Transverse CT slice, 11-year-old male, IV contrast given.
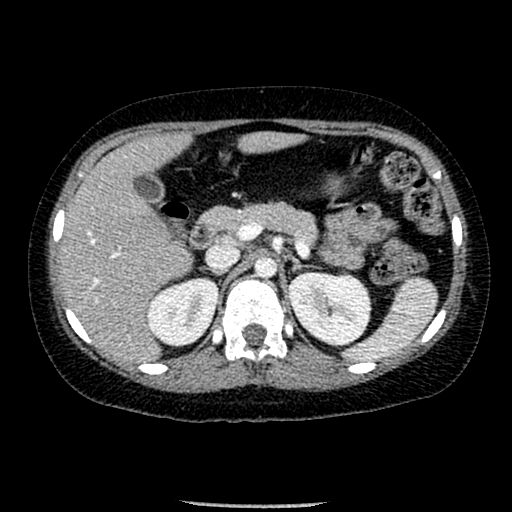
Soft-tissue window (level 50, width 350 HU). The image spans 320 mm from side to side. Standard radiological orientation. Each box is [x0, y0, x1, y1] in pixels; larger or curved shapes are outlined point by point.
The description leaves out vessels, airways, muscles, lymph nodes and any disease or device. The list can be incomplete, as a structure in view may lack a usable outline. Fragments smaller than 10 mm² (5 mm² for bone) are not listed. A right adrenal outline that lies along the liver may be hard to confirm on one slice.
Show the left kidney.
Outline 305,273 349,275 363,285 367,291 370,309 367,326 360,336 350,343 335,345 316,338 302,326 292,307 288,287 294,278.
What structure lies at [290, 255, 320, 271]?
Left adrenal gland.
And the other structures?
Spinal canal: outline 250,326 259,326 263,329 264,334 262,341 257,345 251,344 245,337 244,331 247,327
Liver: outline 166,132 184,132 191,136 191,140 158,170 140,170 132,174 129,188 138,201 155,212 174,239 190,252 192,259 185,273 160,285 145,303 144,322 160,349 159,356 148,362 130,362 105,351 69,305 60,279 61,241 74,197 91,169 128,142; outline 251,132 288,133 301,136 304,138 300,141 276,149 259,152 245,152 239,147 238,141 242,135
Gallbladder: outline 141,172 152,174 159,179 163,187 163,195 160,200 155,202 147,202 141,199 133,191 131,186 132,177 135,174
Spleen: outline 416,276 429,279 437,290 435,312 423,330 406,345 384,358 360,361 343,357 340,353 344,349 365,340 377,330 387,315 400,286 408,278
Stomach: outline 328,172 335,172 339,174 343,177 345,181 345,189 338,196 324,196 316,193 316,189 320,184 322,178
Pancreas: outline 273,202 285,202 313,214 317,227 317,240 313,248 298,237 282,231 265,229 255,221 243,224 234,235 218,240 216,240 215,228 211,223 204,221 196,223 203,213 216,205 241,209 252,204
Duodenum: outline 201,223 208,224 211,227 213,231 212,240 207,247 202,249 195,249 190,245 189,235 192,228 196,224
Small intestine: outline 361,204 379,204 381,214 399,222 400,229 380,242 371,243 366,250 365,264 360,269 344,269 325,263 317,252 324,227 324,215 349,210
Large intestine: outline 173,199 182,200 188,205 191,210 189,222 183,233 175,232 168,225 160,212 160,204 164,201; [357, 146, 373, 164]; outline 390,239 399,240 420,250 425,256 426,267 423,271 395,283 388,285 376,284 370,278 370,270 382,247; outline 394,151 406,153 415,159 435,187 441,205 443,225 441,232 428,233 415,226 406,216 401,196 380,180 379,166 385,156
Right kidney: outline 195,278 209,279 217,288 215,310 206,330 196,340 184,345 171,345 158,339 148,325 147,314 152,299 171,286
Bones: [53, 211, 64, 239]; outline 67,310 71,311 77,318 87,334 90,340 89,341 86,341 74,330 68,320 66,314; [140, 363, 166, 374]; [213, 330, 221, 341]; outline 246,280 267,284 275,294 283,314 281,339 286,350 281,357 269,352 260,356 262,350 267,351 270,347 264,342 267,329 255,321 251,321 241,329 245,341 242,349 250,350 253,357 244,355 229,359 226,355 227,340 222,320 228,296 240,282; [285, 325, 291, 333]; [350, 362, 374, 373]; outline 441,311 445,313 441,325 430,338 426,341 423,341 422,338 426,330; [452, 217, 461, 244]
Skin surface: outline 283,85 339,88 392,102 423,122 453,155 475,194 489,248 487,310 469,362 449,386 430,397 377,411 304,421 193,423 133,413 84,397 62,378 46,354 36,331 28,294 30,231 40,197 56,166 92,125 138,100 209,88